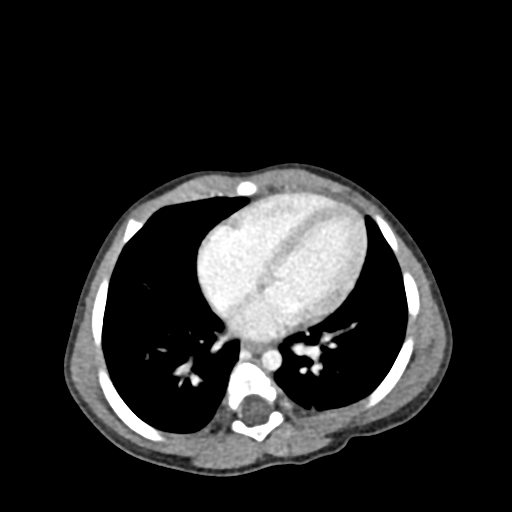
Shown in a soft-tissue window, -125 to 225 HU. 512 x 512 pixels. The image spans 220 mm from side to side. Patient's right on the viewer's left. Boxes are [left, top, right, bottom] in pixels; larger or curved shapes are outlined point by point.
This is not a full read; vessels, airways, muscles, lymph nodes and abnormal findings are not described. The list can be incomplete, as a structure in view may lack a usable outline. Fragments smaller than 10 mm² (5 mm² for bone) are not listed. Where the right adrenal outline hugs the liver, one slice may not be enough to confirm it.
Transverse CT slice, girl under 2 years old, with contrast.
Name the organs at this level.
Right lung, heart, spinal canal, esophagus and left lung.
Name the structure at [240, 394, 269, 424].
Spinal canal.
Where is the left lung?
Outline 368,220 377,227 389,247 401,276 406,309 401,344 387,372 362,397 342,405 301,403 276,380 276,373 284,365 285,354 291,354 302,360 297,366 300,376 310,374 325,381 326,357 340,348 337,340 341,336 349,334 360,324 359,319 352,319 334,329 321,329 313,336 314,341 309,342 312,329 335,313 358,285 368,257.
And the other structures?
Right lung: outline 213,198 242,198 244,203 212,225 195,250 195,281 199,293 221,326 211,331 213,339 210,342 198,337 199,347 190,351 168,372 169,378 176,380 177,402 182,403 182,387 186,383 189,386 187,391 191,392 206,382 197,371 196,363 205,348 207,355 213,358 225,346 236,344 237,357 211,416 196,429 173,431 144,420 120,394 104,352 104,315 110,283 122,251 146,223 163,208 with a hole 145,345 163,345 171,353 153,352 152,359 144,362 141,359
Heart: outline 290,192 321,194 352,207 365,226 363,263 348,293 321,319 270,341 248,339 231,329 210,305 198,276 199,249 209,232 234,213 264,198
Esophagus: [242, 340, 267, 352]
Bones: outline 104,280 107,282 105,304 103,309 100,338 99,342 96,343 92,331 92,313 98,290; outline 101,371 105,373 115,391 126,406 141,421 152,428 160,437 160,439 150,439 138,433 126,424 116,413 108,401 100,383; [124, 220, 141, 241]; [229, 362, 275, 408]; outline 273,412 278,412 281,415 282,420 280,423 271,429 261,440 258,440 244,433 238,432 234,430 232,427 233,423 236,421 240,421 248,428 261,426 269,421 270,415; [237, 182, 255, 194]; outline 409,339 412,342 411,352 401,375 391,389 382,398 371,405 370,401 373,393 389,373 404,344; [377, 217, 397, 249]; [404, 273, 419, 315]
Skin surface: outline 290,163 324,168 354,182 378,200 413,239 437,283 451,328 451,355 439,386 431,398 400,425 361,437 328,455 303,463 268,467 239,475 200,475 157,465 127,453 107,439 82,412 68,388 64,373 64,356 78,300 102,245 131,207 171,180 194,172 252,170